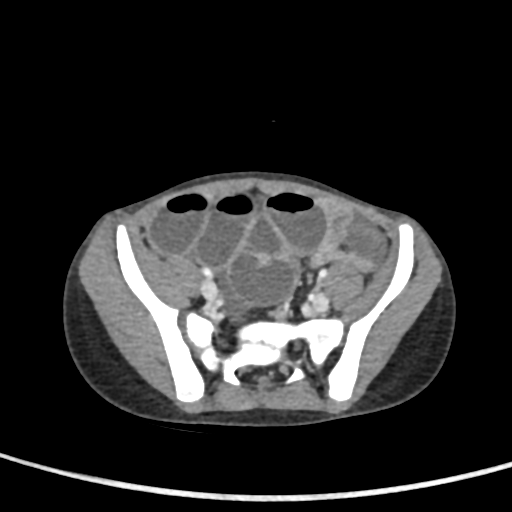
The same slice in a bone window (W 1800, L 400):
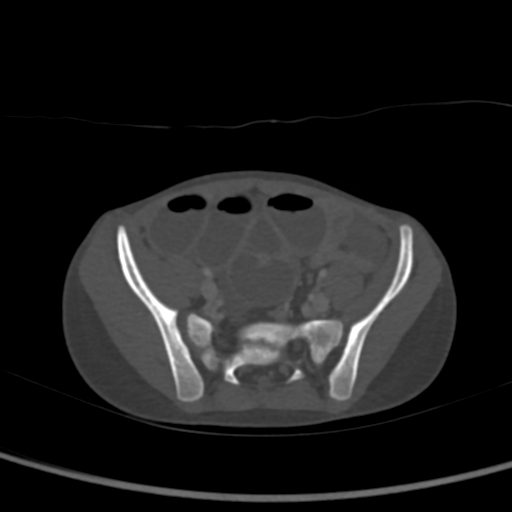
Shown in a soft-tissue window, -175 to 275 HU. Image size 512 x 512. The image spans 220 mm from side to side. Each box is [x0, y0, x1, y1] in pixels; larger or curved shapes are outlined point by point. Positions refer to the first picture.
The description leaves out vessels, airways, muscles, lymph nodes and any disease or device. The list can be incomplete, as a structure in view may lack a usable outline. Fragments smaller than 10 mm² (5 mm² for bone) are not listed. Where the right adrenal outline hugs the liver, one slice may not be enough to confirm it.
Axial CT, 5 y, girl, contrast given.
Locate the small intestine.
Outline 237,191 264,196 278,191 309,194 325,212 327,231 319,247 301,260 299,278 288,300 277,305 230,312 217,275 206,265 189,258 168,258 155,252 145,227 157,209 175,194; [338, 214, 387, 263].
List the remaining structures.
- Large intestine: outline 322,197 342,202 348,205 352,210 350,213 341,215 337,219 336,232 339,242 337,249 342,253 377,264 378,266 374,271 359,271 342,259 332,259 317,267 313,267 312,258 324,243 329,229 329,219 326,210 318,203 318,200
- Skeleton: outline 120,226 126,230 135,261 144,280 160,301 177,312 177,326 203,382 203,393 194,401 183,401 178,398 158,327 149,310 124,278 116,246 116,234; outline 190,314 200,316 209,321 212,325 210,345 218,360 217,364 213,368 209,368 204,363 202,359 202,349 196,345 187,334 186,321; outline 310,320 337,320 343,326 340,341 321,362 318,363 312,358 308,341 303,337 297,337 290,339 281,348 274,361 266,364 249,363 238,367 234,371 237,383 233,384 225,379 224,362 242,347 244,341 240,333 245,327 259,322 296,326; [290, 369, 302, 380]; outline 404,224 408,225 413,233 411,272 401,291 382,310 367,333 351,394 344,400 334,399 329,393 330,373 342,354 350,327 372,310 392,280 400,246 399,228
- Outer skin contour: outline 245,171 279,173 325,184 400,212 416,221 431,237 451,277 455,320 446,357 436,375 420,392 387,409 322,423 239,428 141,419 107,401 84,379 66,342 63,293 71,262 92,227 117,208 175,190 205,176